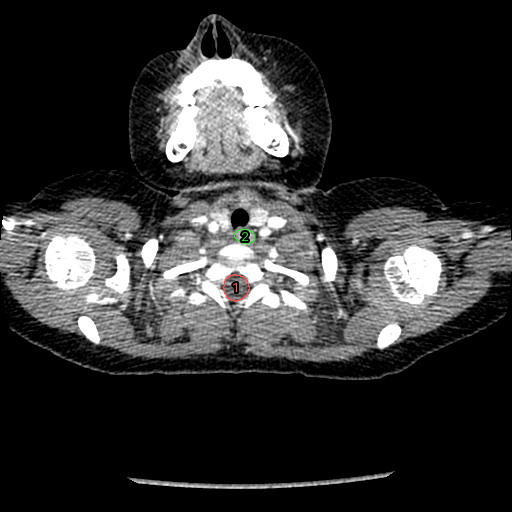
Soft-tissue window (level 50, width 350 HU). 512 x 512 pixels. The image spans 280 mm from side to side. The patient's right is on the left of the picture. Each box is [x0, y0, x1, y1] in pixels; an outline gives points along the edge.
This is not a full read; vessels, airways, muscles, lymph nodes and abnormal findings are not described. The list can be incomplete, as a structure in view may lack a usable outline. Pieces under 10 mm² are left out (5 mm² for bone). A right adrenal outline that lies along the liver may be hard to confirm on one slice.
Transverse CT slice, boy, 5 years old, IV and oral contrast given.
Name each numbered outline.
1: vertebral canal
2: esophagus
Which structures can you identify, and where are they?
[{"structure": "vertebral canal", "location": ["outline 233,274 243,276 247,280 249,286 247,294 242,299 236,301 228,298 224,293 223,288 225,279"]},
{"structure": "esophagus", "location": ["[234, 229, 254, 244]"]},
{"structure": "bone", "location": ["outline 56,236 64,239 69,236 76,236 86,242 92,249 94,256 92,274 83,285 75,288 58,287 56,285 57,282 48,275 45,261 46,250 52,238", "outline 82,316 88,317 94,323 99,337 99,340 97,342 87,337 79,328 78,320", "[87, 293, 97, 302]", "[99, 298, 114, 303]", "outline 121,254 127,260 129,266 129,276 128,283 126,286 127,288 124,291 119,292 112,287 106,285 105,281 108,278 111,278 116,273 116,256", "[141, 240, 158, 266]", "outline 202,258 205,258 206,260 206,263 202,267 199,267 191,271 185,271 178,274 175,278 172,279 166,279 163,276 165,271 177,265 190,261 197,261", "outline 238,56 238,60 250,66 259,77 261,94 266,100 261,106 265,112 264,123 277,126 285,134 288,143 287,156 280,158 255,142 250,131 251,123 245,111 247,108 254,110 258,106 252,106 245,100 244,90 240,85 222,81 197,87 188,93 193,98 193,103 186,106 195,108 195,114 189,118 195,127 194,140 181,159 172,161 166,151 167,144 178,128 180,120 189,118 184,114 184,107 180,102 185,80 206,62 223,61", "[174, 290, 183, 295]", "[190, 293, 206, 304]", "outline 215,263 218,263 225,267 233,268 223,279 211,279 209,281 220,290 219,296 223,303 222,306 204,291 204,288 202,286 202,283 209,279 206,275 207,271", "outline 233,244 245,246 251,250 252,254 248,257 243,257 241,259 230,259 229,256 220,253 220,251 226,246", "[237, 264, 263, 281]", "outline 260,284 266,284 269,290 279,298 279,304 276,307 263,303 263,295 260,296 254,302 247,305 247,299 250,292 257,285", "outline 266,260 272,261 274,264 291,270 295,270 307,276 308,282 305,285 302,285 293,277 285,273 274,272 267,269 264,266 264,262", "[282, 291, 304, 308]", "outline 328,248 334,253 337,260 337,265 334,277 327,281 324,279 325,273 322,266 322,253 324,250", "outline 390,324 396,324 400,328 400,333 397,338 391,343 383,347 380,347 378,345 378,336 380,332", "outline 411,246 430,251 436,255 440,263 436,290 431,294 425,293 423,299 415,304 402,301 394,295 388,285 384,272 385,264 390,258 403,256 405,251"]},
{"structure": "body surface (skin)", "location": ["outline 213,20 287,40 312,60 323,81 331,114 331,137 324,167 328,182 340,183 373,176 402,178 425,186 445,200 484,202 509,214 510,298 495,322 397,373 368,380 276,373 108,374 62,359 27,341 14,330 1,298 1,213 14,202 31,197 61,178 91,170 124,167 130,158 129,102 138,75 152,59 185,45"]}]